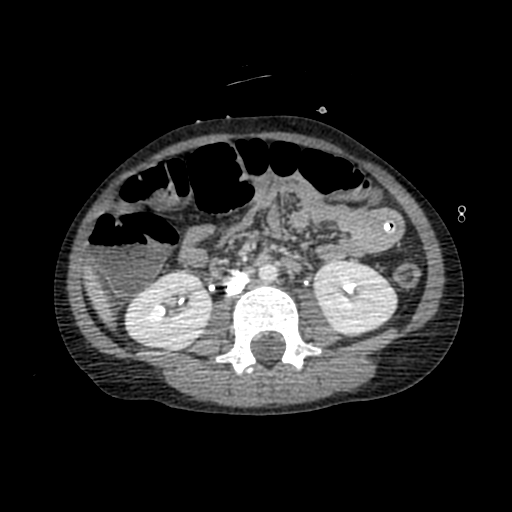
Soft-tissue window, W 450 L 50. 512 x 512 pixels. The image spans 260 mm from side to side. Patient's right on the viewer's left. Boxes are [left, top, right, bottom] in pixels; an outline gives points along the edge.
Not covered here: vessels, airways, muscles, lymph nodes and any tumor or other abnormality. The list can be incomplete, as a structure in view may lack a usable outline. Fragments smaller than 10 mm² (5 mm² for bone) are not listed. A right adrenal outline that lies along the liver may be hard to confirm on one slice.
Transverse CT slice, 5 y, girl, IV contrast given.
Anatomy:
- Liver: outline 84,262 86,262 89,265 103,288 109,309 112,326 111,327 108,325 98,311 90,295 84,278
- Small intestine: outline 274,180 293,182 315,198 331,204 364,210 391,208 403,216 405,231 395,244 376,251 348,257 325,257 316,251 317,243 342,240 345,235 341,229 312,227 293,238 282,239 270,237 265,226 258,223 239,231 225,242 210,241 209,261 198,270 178,261 183,239 190,228 237,219 262,197 263,183; outline 262,252 271,256 301,256 304,263 304,268 297,273 283,269 267,261 263,261 254,265 249,265 251,261
- Large intestine: outline 250,136 282,138 351,158 369,173 377,191 366,200 339,201 316,194 298,175 258,176 255,184 259,193 250,204 225,218 190,213 183,223 176,249 156,276 130,297 123,300 112,298 86,253 86,239 99,212 120,183 132,172 174,152 203,142; [392, 262, 421, 290]
- Right kidney: outline 174,272 196,277 210,295 207,323 198,336 184,348 165,350 142,345 125,328 126,312 132,301 157,279
- Left kidney: outline 340,260 356,261 369,266 395,291 396,309 380,326 363,333 344,334 329,324 314,292 313,279 322,266
- Skeleton: outline 264,285 285,293 291,299 297,314 297,328 301,340 318,347 321,352 318,355 305,356 301,367 297,368 282,361 286,344 280,332 274,329 259,331 259,334 250,341 250,351 255,362 238,373 230,361 216,361 216,358 228,353 234,346 233,313 239,300
- Outer skin contour: outline 236,116 300,116 324,122 390,164 441,217 461,265 463,307 447,352 422,379 391,395 312,411 282,415 230,415 116,397 101,389 72,358 56,319 54,274 62,243 80,209 121,164 159,136 195,122